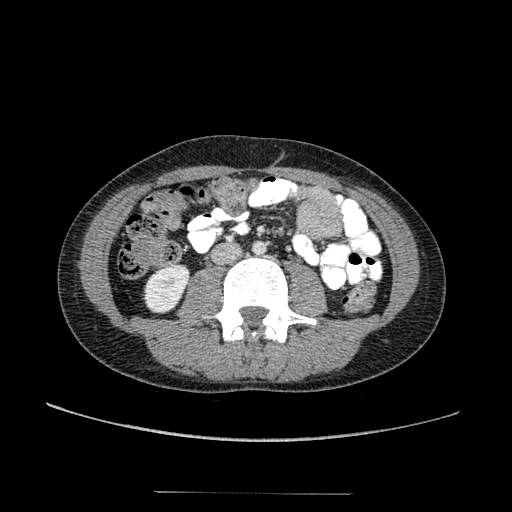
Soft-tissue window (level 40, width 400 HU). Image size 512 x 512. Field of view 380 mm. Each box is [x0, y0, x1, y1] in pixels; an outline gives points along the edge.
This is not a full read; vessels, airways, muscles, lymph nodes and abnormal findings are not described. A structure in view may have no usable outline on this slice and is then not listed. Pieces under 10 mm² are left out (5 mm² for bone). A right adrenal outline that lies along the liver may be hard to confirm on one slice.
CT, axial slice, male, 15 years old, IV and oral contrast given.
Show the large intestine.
Outline 220,175 256,177 259,180 258,186 248,195 240,215 229,215 217,199 190,206 180,213 177,228 165,233 181,249 177,262 152,268 134,279 118,275 116,255 125,240 125,220 137,202 159,188 173,187 178,183 203,185; outline 361,280 366,280 377,284 376,298 372,307 366,313 361,315 351,315 343,310 340,304 340,299 341,296 350,287.
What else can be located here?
Small intestine: outline 268,174 329,188 356,201 365,211 382,246 381,281 361,277 336,290 330,289 318,269 303,260 291,245 296,214 291,201 253,209 249,216 251,230 246,235 225,233 205,252 196,252 186,235 189,220 214,206 231,219 241,218 251,194 260,188 262,178
Right kidney: outline 174,265 184,266 188,270 189,275 185,288 178,301 172,308 161,313 153,312 144,302 142,290 152,275 163,268
Skeleton: outline 248,258 262,258 277,264 287,285 287,306 294,313 313,318 315,323 290,324 285,340 280,342 266,337 263,319 269,311 267,308 242,306 238,310 242,318 239,326 243,331 242,337 234,340 225,339 222,324 215,316 223,307 224,281 228,272 237,263
Outer skin contour: outline 219,135 296,140 327,148 374,172 413,207 437,243 445,274 441,314 431,335 414,354 380,375 323,391 184,393 121,375 98,361 80,344 66,322 58,294 60,252 74,219 104,185 130,166 180,142